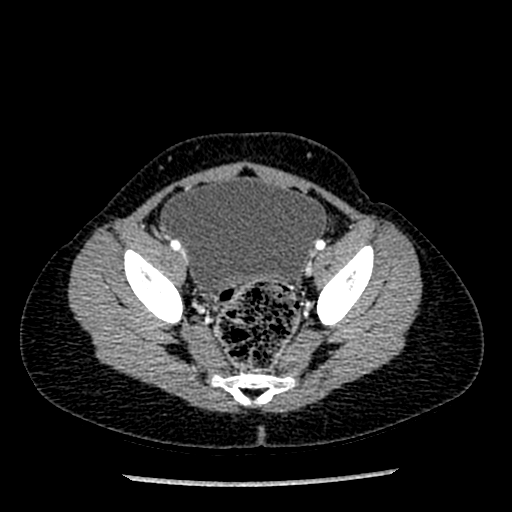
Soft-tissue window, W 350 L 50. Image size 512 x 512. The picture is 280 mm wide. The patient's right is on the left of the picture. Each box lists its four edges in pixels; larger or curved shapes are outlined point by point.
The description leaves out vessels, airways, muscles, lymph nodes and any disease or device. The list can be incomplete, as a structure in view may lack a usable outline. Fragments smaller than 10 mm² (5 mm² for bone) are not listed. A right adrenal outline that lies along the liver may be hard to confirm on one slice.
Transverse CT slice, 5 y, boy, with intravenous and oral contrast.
On this slice:
Large intestine: left=216, top=285, right=237, bottom=308
Urinary bladder: outline (236, 177) (280, 184) (313, 198) (323, 207) (323, 232) (304, 268) (294, 279) (251, 278) (216, 290) (202, 289) (192, 278) (183, 246) (162, 229) (161, 211) (172, 197) (196, 186); 41.2 cm²
Rectum: outline (259, 280) (292, 286) (298, 299) (299, 316) (295, 332) (275, 363) (266, 371) (254, 372) (240, 369) (229, 360) (218, 340) (215, 323) (220, 313) (245, 286); 17.3 cm²
Bones: outline (127, 250) (137, 253) (173, 284) (182, 303) (182, 311) (179, 319) (174, 322) (164, 321) (152, 313) (134, 293) (127, 280) (124, 268) (124, 256); outline (240, 373) (274, 376) (276, 378) (289, 377) (293, 380) (293, 385) (283, 391) (275, 393) (269, 401) (261, 404) (257, 402) (257, 399) (270, 389) (268, 386) (239, 386) (238, 389) (250, 402) (248, 404) (243, 404) (236, 400) (222, 386) (215, 386) (212, 382) (212, 379) (216, 375) (225, 380) (229, 377) (238, 376); outline (364, 246) (369, 246) (373, 254) (372, 270) (368, 282) (358, 299) (341, 319) (334, 324) (325, 324) (319, 317) (317, 305) (319, 296) (327, 283)
Skin surface: outline (257, 131) (298, 134) (334, 151) (350, 166) (373, 198) (401, 213) (446, 258) (469, 291) (482, 324) (483, 356) (472, 383) (453, 400) (387, 431) (349, 441) (290, 448) (210, 450) (166, 445) (99, 427) (53, 405) (34, 383) (19, 345) (24, 304) (44, 265) (145, 164) (166, 148) (204, 134)